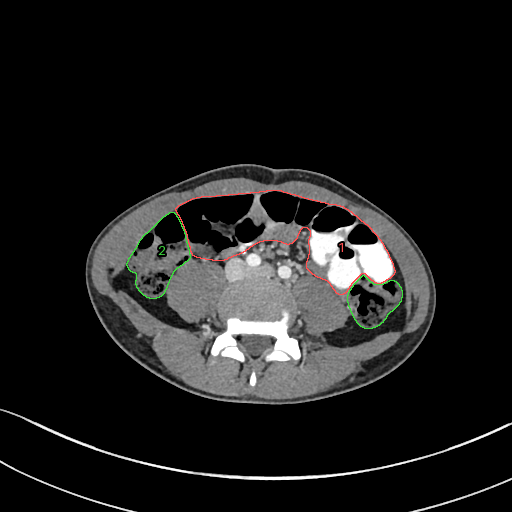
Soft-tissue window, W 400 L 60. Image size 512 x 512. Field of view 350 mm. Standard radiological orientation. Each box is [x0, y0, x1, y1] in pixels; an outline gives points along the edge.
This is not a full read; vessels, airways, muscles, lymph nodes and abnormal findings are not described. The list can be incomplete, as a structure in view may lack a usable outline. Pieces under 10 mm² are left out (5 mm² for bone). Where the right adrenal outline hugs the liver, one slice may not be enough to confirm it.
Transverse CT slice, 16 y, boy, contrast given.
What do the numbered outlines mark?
1: small intestine
2: large intestine
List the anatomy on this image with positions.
- Small intestine: outline 266,190 281,190 348,209 381,240 393,263 394,274 376,283 362,273 345,293 336,293 326,280 306,268 310,235 306,227 300,230 292,243 264,240 224,260 192,255 186,232 175,210 178,205 201,196
- Large intestine: outline 169,212 174,212 181,223 190,258 173,272 161,296 149,298 136,287 136,274 128,269 126,263 142,236; [347, 275, 402, 328]
- Skeleton: outline 284,312 287,314 286,333 290,338 296,340 298,344 300,356 297,359 294,359 289,354 287,355 289,359 284,361 267,359 266,357 274,350 277,339 272,335 258,333 236,333 231,335 236,342 236,347 243,354 244,358 242,361 223,356 221,354 223,351 222,348 217,355 212,354 212,346 216,338 227,330 227,321 230,318 252,322 274,322 280,321 284,317; [250, 373, 255, 385]
- Outer skin contour: outline 238,164 308,170 333,178 384,211 415,242 433,277 435,308 424,338 398,367 367,385 313,401 235,403 196,395 165,381 140,365 111,338 94,310 86,286 86,261 96,237 115,217 141,200 203,172